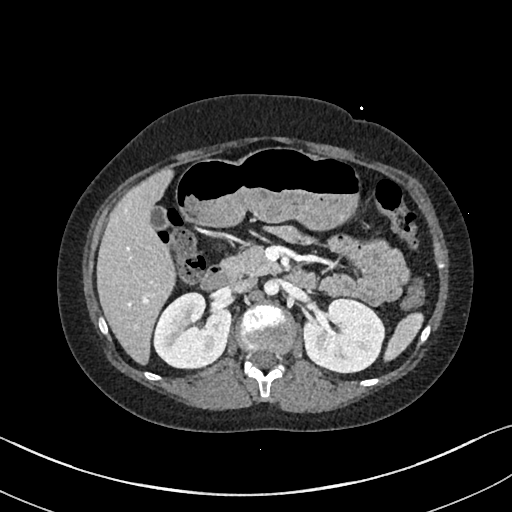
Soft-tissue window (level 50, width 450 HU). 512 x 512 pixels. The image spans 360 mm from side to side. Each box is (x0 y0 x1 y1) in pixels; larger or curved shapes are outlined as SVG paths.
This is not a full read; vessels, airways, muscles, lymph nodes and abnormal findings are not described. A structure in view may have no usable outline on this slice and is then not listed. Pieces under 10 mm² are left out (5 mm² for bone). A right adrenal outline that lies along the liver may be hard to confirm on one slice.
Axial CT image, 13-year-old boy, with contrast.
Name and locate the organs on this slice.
Spinal canal: outline M262 350H267L275 356L276 361L271 367L263 368L254 363L252 356L255 353Z. Liver at outline M165 168L172 170L173 175L161 197L148 210L147 224L169 254L174 284L153 323L149 354L144 365L127 353L104 313L97 288V263L104 228L114 206L138 184Z. Gallbladder at outline M157 206H161L165 213L167 224L163 229H156L152 227L149 223V212L152 208Z. The spleen is at outline M412 313H420L423 316V320L419 329L411 341L398 355L389 361H385L383 355L396 327L405 316Z. The stomach is at outline M269 146L287 147L354 165L360 177L361 194L352 217L335 228L320 231L309 229L296 219L266 223L250 211L235 227L195 225L183 217L176 203V186L188 166L204 159L237 161L252 151Z. The pancreas is at outline M256 245L263 246V254L272 262L277 264L280 267L281 271L276 275L245 276L235 281H229L225 268L220 261L226 256L235 255L247 248Z. Duodenum: outline M214 264H220L222 266L226 281L220 287L211 290H205L200 286V282L207 269Z. Small intestine: outline M264 225L292 226L317 238L318 240L308 244L292 243L266 231L262 227Z; outline M338 232H346L364 240L381 237L392 248L401 252L411 272V278L401 287L403 292L396 300L383 301L375 307L355 297H333L319 289L300 287L283 277L295 266L301 265L310 272L314 271L321 279L336 272H346L354 279H359L362 272L345 256L332 251L327 244V239Z. The large intestine is at outline M171 205L175 207L184 220L185 227L194 233L197 249L201 253H204L208 259L207 267L201 279L196 284L186 283L179 278L172 256L157 233L168 226L165 209Z; outline M385 176L392 178L402 187L404 204L410 210L418 213L417 224L419 230L416 237L419 241V247L417 250L409 248L399 236L392 232L391 221L383 217L376 207L373 187L379 179Z; outline M416 275H422L425 280V296L423 304L411 310H404L400 307L401 300L412 278Z. The right kidney is at outline M188 292H195L204 299L202 310L190 321L192 327L201 329L208 315L216 309L224 308L230 314L229 330L223 351L214 361L197 368H177L158 354L154 347V335L158 320L166 307Z. Left kidney at outline M337 299H349L367 306L383 324L384 336L379 353L363 369L340 372L326 368L314 362L306 350L304 326L307 321L328 334L343 333L328 314L330 304Z. Bones: (100 319 107 332); (145 372 159 379); outline M260 305H269L278 308L281 311L284 320L279 321L277 324L266 325L261 329H254L252 331L242 334V323L245 313Z; outline M246 362H250L264 376H266L278 366L283 367L281 376L275 378L271 382L269 387V394L266 397H263L261 395L260 387L257 380L255 378L250 377L244 370Z; (361 379 377 385); (421 327 429 340). The skin surface is at outline M232 94L314 98L388 129L434 170L461 212L473 261L471 303L463 335L453 357L430 387L413 402L383 419L325 431L256 429L214 433L167 427L131 413L107 396L84 372L70 349L60 318L56 272L62 236L81 195L98 173L152 122L186 104Z.